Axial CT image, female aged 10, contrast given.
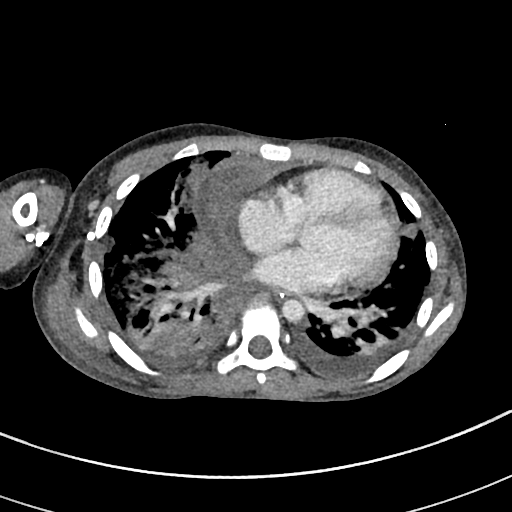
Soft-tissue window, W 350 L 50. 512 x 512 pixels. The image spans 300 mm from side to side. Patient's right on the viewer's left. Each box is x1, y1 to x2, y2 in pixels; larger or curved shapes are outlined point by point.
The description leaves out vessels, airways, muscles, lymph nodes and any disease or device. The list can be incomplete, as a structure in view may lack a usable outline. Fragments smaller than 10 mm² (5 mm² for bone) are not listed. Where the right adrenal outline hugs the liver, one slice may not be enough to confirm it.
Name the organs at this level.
Spinal canal, right lung, left lung, heart, esophagus and nipple region of the left breast.
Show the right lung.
Outline [183, 158, 188, 159, 188, 163, 177, 172, 172, 187, 167, 188, 169, 205, 166, 211, 154, 214, 157, 219, 165, 222, 169, 231, 162, 231, 156, 225, 153, 227, 152, 234, 143, 231, 141, 246, 134, 246, 128, 253, 123, 252, 120, 259, 109, 264, 106, 257, 116, 245, 116, 239, 110, 232, 110, 225, 116, 219, 130, 193, 161, 168]; x1=176 y1=215 x2=188 y2=236; x1=208 y1=153 x2=221 y2=159.
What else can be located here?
Spinal canal: x1=249 y1=336 x2=270 y2=359
Left lung: outline [311, 328, 316, 330, 321, 338, 327, 338, 343, 342, 345, 346, 348, 348, 348, 351, 346, 353, 332, 353, 321, 347, 308, 334, 308, 331]; outline [418, 235, 423, 238, 429, 279, 422, 287, 421, 295, 411, 317, 404, 325, 399, 325, 390, 321, 390, 315, 398, 306, 396, 304, 382, 307, 372, 298, 378, 290, 389, 291, 395, 288, 393, 283, 388, 280, 388, 277, 393, 266, 398, 261, 402, 240, 407, 239, 413, 242]; x1=395 y1=196 x2=411 y2=219
Heart: outline [313, 169, 333, 169, 365, 178, 384, 189, 393, 202, 399, 221, 395, 258, 385, 278, 366, 293, 317, 298, 283, 286, 244, 279, 254, 265, 255, 257, 240, 237, 240, 208, 259, 189]
Esophagus: x1=272 y1=287 x2=293 y2=304
Nipple region of the left breast: x1=391 y1=160 x2=402 y2=170
Skeleton: x1=12 y1=192 x2=37 y2=226; x1=76 y1=310 x2=96 y2=336; x1=88 y1=262 x2=101 y2=296; x1=95 y1=207 x2=111 y2=237; outline [110, 332, 114, 333, 122, 340, 139, 357, 145, 366, 154, 373, 148, 373, 136, 369, 123, 359, 114, 349, 110, 342]; x1=116 y1=174 x2=138 y2=199; x1=175 y1=144 x2=197 y2=158; outline [266, 306, 277, 317, 279, 324, 277, 342, 281, 352, 295, 367, 288, 369, 274, 365, 262, 370, 240, 364, 224, 373, 220, 372, 218, 369, 219, 362, 232, 354, 242, 342, 243, 318, 246, 312] with a hole [259, 333, 267, 337, 272, 346, 272, 353, 264, 359, 256, 359, 247, 351, 249, 340]; x1=228 y1=332 x2=235 y2=345; x1=257 y1=373 x2=265 y2=382; x1=260 y1=144 x2=290 y2=160; x1=285 y1=335 x2=289 y2=342; x1=354 y1=162 x2=369 y2=173; outline [404, 350, 408, 352, 407, 357, 397, 369, 381, 379, 373, 381, 369, 380, 381, 365, 396, 354]; x1=401 y1=192 x2=420 y2=217; x1=417 y1=298 x2=432 y2=326; x1=426 y1=242 x2=437 y2=268; outline [450, 304, 452, 305, 450, 314, 430, 334, 427, 335, 426, 331, 436, 316]
Outer skin contour: outline [187, 123, 210, 123, 283, 138, 355, 138, 380, 146, 404, 161, 446, 211, 459, 236, 465, 261, 463, 313, 452, 334, 432, 358, 383, 391, 343, 401, 205, 396, 152, 398, 106, 385, 69, 364, 42, 332, 29, 289, 22, 285, 1, 289, 1, 179, 33, 168, 50, 168, 78, 179, 125, 143, 155, 130]